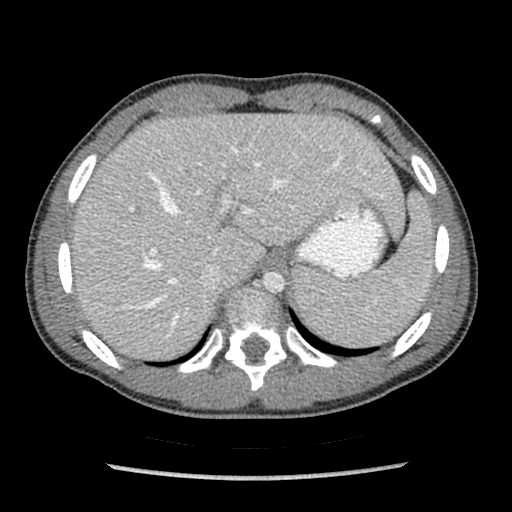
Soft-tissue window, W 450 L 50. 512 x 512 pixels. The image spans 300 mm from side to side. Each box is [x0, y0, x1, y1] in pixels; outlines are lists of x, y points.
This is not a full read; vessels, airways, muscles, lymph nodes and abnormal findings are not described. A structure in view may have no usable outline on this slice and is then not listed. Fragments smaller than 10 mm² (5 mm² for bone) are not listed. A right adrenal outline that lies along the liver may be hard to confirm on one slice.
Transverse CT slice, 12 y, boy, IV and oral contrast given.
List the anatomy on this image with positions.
Spinal canal: [241, 336, 268, 360]
Left lung: outline 299,325 303,327 311,335 324,344 326,344 328,346 327,349 321,349 315,344 311,343 301,333; [343, 351, 355, 354]
Esophagus: [265, 247, 292, 265]
Liver: outline 198,114 319,115 349,123 378,148 391,167 404,199 403,229 395,239 387,221 373,205 355,197 343,200 330,207 299,235 282,243 265,245 261,261 233,287 221,284 224,270 220,265 202,268 199,282 215,298 194,343 179,355 167,359 131,357 107,344 93,328 78,301 73,276 78,204 102,162 128,136 162,118
Spleen: outline 412,186 417,188 427,204 433,236 431,281 425,303 405,330 384,343 347,347 325,340 302,321 291,305 291,265 302,264 345,283 374,271 396,252 406,235 410,225 407,197
Stomach: outline 348,200 366,202 382,216 387,225 389,242 377,267 356,279 342,281 306,263 294,262 293,252 286,245 308,231 330,209
Skeleton: [58, 243, 72, 292]; outline 91,155 95,156 95,163 93,169 80,194 73,202 71,202 68,198 68,191 71,181 82,162; outline 84,330 93,334 110,350 119,366 118,368 109,365 100,359 88,347 84,341 82,333; outline 217,329 221,333 221,347 211,358 208,366 191,372 180,371 180,366 194,357 204,347 215,330; outline 254,320 257,324 261,325 262,329 273,329 279,336 281,348 285,353 285,357 283,359 272,365 265,372 262,379 263,383 255,390 251,388 251,381 247,373 230,359 225,357 230,348 230,337 235,331 234,328 242,330 246,321 251,322 with a hole 253,331 265,338 270,345 264,356 265,363 259,366 247,365 244,361 245,356 240,349 241,341; outline 290,327 293,328 311,347 330,357 335,363 329,367 304,363 299,355 292,350 288,345 286,333 288,328; outline 428,312 430,314 430,319 423,333 404,351 397,355 393,355 397,341 420,317; outline 412,156 419,157 432,173 436,185 436,190 434,193 428,191 418,179 412,165; [435, 226, 449, 272]
Outer skin contour: outline 200,72 248,78 315,72 351,80 384,99 432,150 450,177 465,209 478,270 475,311 469,328 456,349 434,370 369,403 335,413 290,419 203,419 166,413 137,403 71,369 44,344 30,316 24,277 30,230 50,180 82,137 122,98 156,80